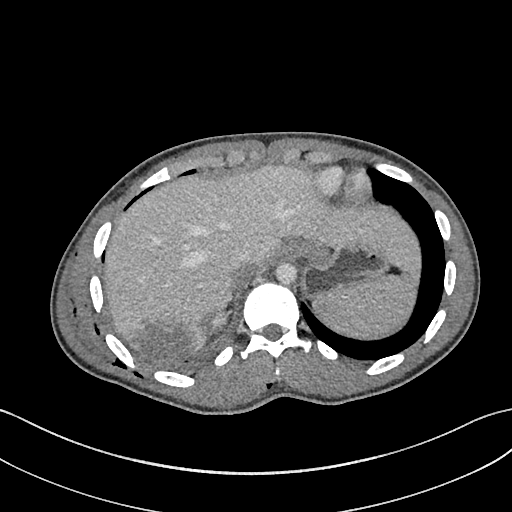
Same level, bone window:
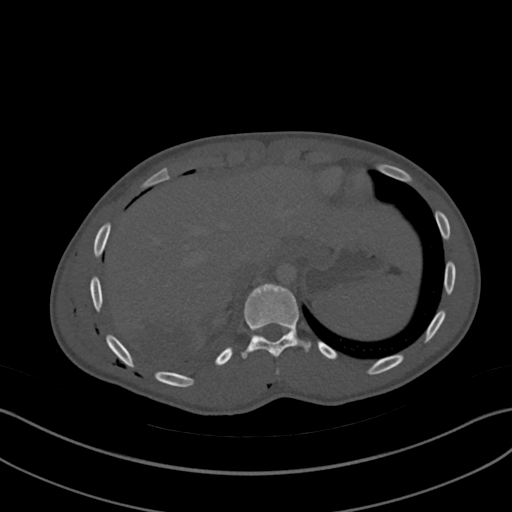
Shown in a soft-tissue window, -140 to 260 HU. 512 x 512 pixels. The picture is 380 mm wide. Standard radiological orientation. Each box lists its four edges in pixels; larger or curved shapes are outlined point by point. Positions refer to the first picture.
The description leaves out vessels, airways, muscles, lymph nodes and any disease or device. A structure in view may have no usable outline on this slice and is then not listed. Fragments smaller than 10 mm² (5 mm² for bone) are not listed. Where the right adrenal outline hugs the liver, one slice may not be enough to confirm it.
CT, axial slice, 15 y, boy, contrast given.
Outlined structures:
| Label | Position |
|---|---|
| Spinal canal | left=263, top=323, right=282, bottom=340 |
| Left lung | outline (371, 170) (404, 182) (427, 203) (443, 243) (445, 266) (441, 298) (425, 330) (396, 353) (377, 359) (359, 359) (337, 351) (317, 336) (308, 324) (303, 308) (328, 330) (362, 342) (389, 338) (402, 330) (412, 317) (422, 278) (422, 246) (418, 234) (399, 210) (391, 203) (376, 198) (369, 173) |
| Heart | left=313, top=165, right=371, bottom=204 |
| Esophagus | left=282, top=240, right=330, bottom=263 |
| Liver | outline (276, 164) (300, 171) (328, 204) (382, 207) (399, 215) (412, 230) (419, 246) (417, 286) (402, 274) (376, 243) (345, 238) (331, 244) (290, 236) (283, 240) (271, 258) (239, 270) (229, 300) (206, 318) (204, 339) (198, 350) (180, 356) (157, 357) (133, 347) (114, 323) (104, 282) (106, 251) (122, 216) (145, 194) (179, 178) |
| Spleen | outline (391, 276) (413, 287) (416, 296) (404, 324) (390, 335) (378, 338) (351, 337) (326, 324) (313, 306) (316, 300) (329, 294) (354, 289) |
| Stomach | outline (347, 240) (366, 242) (380, 248) (389, 260) (388, 270) (364, 283) (337, 289) (313, 299) (306, 298) (300, 290) (301, 268) (307, 263) (318, 265) (326, 263) (336, 247) |
| Right kidney | left=207, top=310, right=228, bottom=334 |
| Skeleton | left=89, top=276, right=102, bottom=311; outline (107, 222) (111, 225) (110, 233) (105, 247) (100, 255) (96, 257) (93, 252) (93, 242) (95, 235) (98, 230); outline (108, 334) (111, 334) (119, 340) (129, 352) (132, 357) (134, 365) (133, 367) (130, 367) (123, 362) (110, 349) (106, 342) (106, 336); outline (165, 167) (167, 168) (169, 179) (148, 185) (146, 187) (141, 187) (141, 185) (148, 178); left=154, top=371, right=193, bottom=387; left=215, top=347, right=232, bottom=366; outline (265, 283) (280, 285) (292, 293) (298, 311) (295, 328) (296, 337) (299, 340) (310, 342) (311, 345) (307, 351) (301, 345) (297, 345) (284, 348) (277, 357) (265, 349) (254, 350) (249, 352) (245, 358) (242, 357) (241, 353) (248, 346) (253, 334) (261, 335) (274, 342) (289, 331) (288, 328) (274, 322) (255, 330) (250, 329) (247, 324) (244, 317) (244, 305) (247, 297) (255, 288); outline (318, 341) (324, 343) (331, 348) (337, 354) (337, 356) (334, 359) (327, 358) (318, 349); outline (397, 354) (401, 354) (403, 356) (403, 359) (396, 366) (377, 374) (370, 374) (367, 372) (378, 360); outline (380, 164) (395, 166) (403, 170) (410, 176) (411, 180) (404, 181) (382, 172) (377, 167); outline (440, 310) (443, 310) (445, 312) (445, 317) (433, 336) (428, 341) (424, 342) (426, 331) (434, 317); left=435, top=210, right=450, bottom=239; left=444, top=261, right=456, bottom=294 |
| Outer skin contour | outline (256, 132) (319, 132) (355, 138) (399, 154) (437, 182) (463, 218) (479, 266) (477, 305) (458, 343) (424, 372) (382, 393) (335, 404) (279, 397) (248, 411) (225, 415) (188, 411) (96, 377) (79, 367) (56, 338) (50, 300) (60, 261) (90, 211) (123, 176) (159, 152) (202, 138) |